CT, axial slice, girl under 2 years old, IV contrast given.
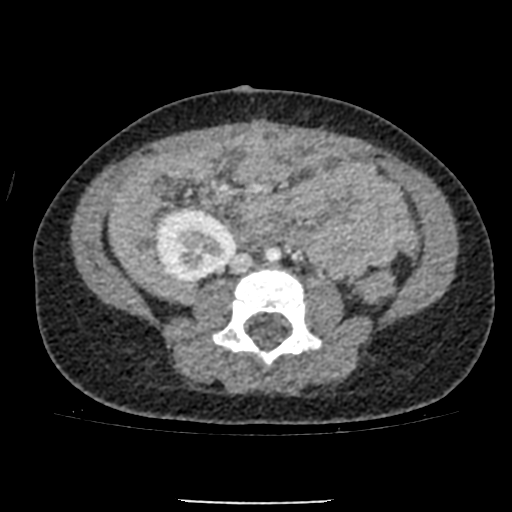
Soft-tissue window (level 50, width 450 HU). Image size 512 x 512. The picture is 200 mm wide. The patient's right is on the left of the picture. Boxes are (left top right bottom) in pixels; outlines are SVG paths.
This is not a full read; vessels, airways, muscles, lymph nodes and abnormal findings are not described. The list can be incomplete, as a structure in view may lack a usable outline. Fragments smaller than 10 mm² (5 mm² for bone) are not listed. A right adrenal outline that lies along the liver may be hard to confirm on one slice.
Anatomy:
Small intestine: outline M252 124L266 126L290 140L341 150L384 171L396 182L407 200L421 240L419 255L411 259L399 253L392 264L369 265L359 279L341 283L320 272L300 249L288 243H272L256 252L243 251L229 227L218 216L204 209L182 206L169 209L158 217L153 229V247L157 265L164 276L177 284L195 287L191 302L178 304L166 301L140 287L122 267L108 239V210L121 185L143 162L156 154L216 142Z
Right kidney: outline M188 208L201 210L220 221L231 234L236 249L232 259L213 273L195 281L179 282L169 277L160 266L156 251V229L160 219L168 212Z
Large intestine: (352 268 398 305)
Bones: outline M262 271L282 272L299 284L305 308L304 323L319 341L317 347L298 353H283L267 362L257 352L234 351L215 341L214 336L224 329L232 318V307L236 301L239 284L248 276Z with a hole M264 311L281 313L292 325V333L269 352H260L243 328L250 316Z
Skin surface: outline M234 87L310 93L373 112L423 145L468 192L489 239L494 271V309L487 339L476 362L467 375L439 400L393 417L336 425L221 426L159 420L131 415L99 403L74 386L52 361L37 320L33 249L38 228L53 198L95 150L135 120L189 96Z